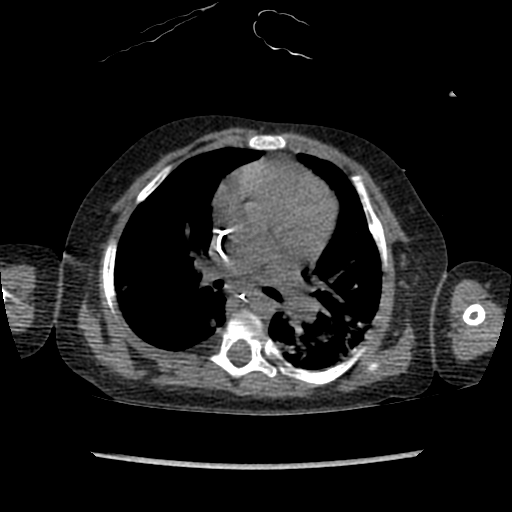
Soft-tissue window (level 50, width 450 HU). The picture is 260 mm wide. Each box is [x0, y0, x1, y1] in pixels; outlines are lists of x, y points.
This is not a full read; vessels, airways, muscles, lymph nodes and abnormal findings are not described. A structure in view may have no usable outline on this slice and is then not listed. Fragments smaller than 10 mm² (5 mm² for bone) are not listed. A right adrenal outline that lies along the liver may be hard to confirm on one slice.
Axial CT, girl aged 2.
On this slice:
- Vertebral canal: [227, 340, 250, 363]
- Right lung: outline 221,148 245,149 249,152 249,160 220,179 209,202 209,244 205,250 191,249 188,255 193,261 194,271 200,276 197,287 208,286 220,292 225,299 225,319 218,324 212,317 208,323 213,332 189,347 176,351 157,347 133,330 120,308 114,284 118,243 138,205 174,170 190,158; [215, 281, 222, 288]; area 39.9 cm²
- Left lung: outline 299,154 328,160 345,172 361,202 381,262 379,304 362,340 341,359 321,369 293,365 268,334 270,320 276,312 285,313 297,325 312,321 320,310 320,304 310,294 313,288 302,271 320,255 332,234 338,214 334,193 298,160; area 29.9 cm²
- Heart: outline 264,155 290,157 305,166 332,189 339,207 331,235 306,273 247,286 227,277 210,258 213,231 211,200 226,174; area 34.0 cm²
- Esophagus: [234, 290, 253, 305]
- Bone: [103, 246, 115, 306]; outline 159,174 161,174 154,182 154,186 152,187 152,189 143,199 138,200 138,195 140,192; outline 233,320 242,322 242,324 253,333 251,338 256,339 261,346 259,349 259,354 269,366 275,369 275,374 273,376 270,376 261,370 252,370 244,374 233,375 211,359 220,353 224,340 224,334 228,331 229,323 with a hole 239,338 245,339 250,344 252,350 252,359 242,368 236,368 233,366 225,355 230,345; [250, 136, 284, 147]; [265, 340, 278, 356]; outline 358,353 359,355 343,372 325,383 315,384 295,376 291,377 283,373 281,370 281,368 285,368 287,366 284,363 286,362 288,365 291,365 296,370 303,370 310,373 323,372 341,364 347,363; outline 356,176 359,177 359,181 363,186 369,205 383,230 386,250 385,260 379,243 370,230 368,217 362,202 363,196 358,190 356,183 353,179; [463, 304, 485, 325]
- Body surface (skin): outline 202,115 327,126 355,134 390,156 405,173 437,224 454,260 483,262 510,275 510,300 481,374 467,385 436,383 409,399 357,409 292,415 243,415 162,409 116,401 79,376 53,347 30,352 23,350 16,342 1,303 1,244 58,246 65,239 89,190 123,152 164,124